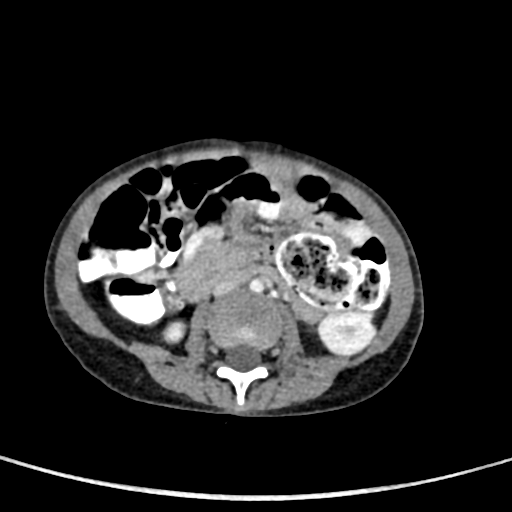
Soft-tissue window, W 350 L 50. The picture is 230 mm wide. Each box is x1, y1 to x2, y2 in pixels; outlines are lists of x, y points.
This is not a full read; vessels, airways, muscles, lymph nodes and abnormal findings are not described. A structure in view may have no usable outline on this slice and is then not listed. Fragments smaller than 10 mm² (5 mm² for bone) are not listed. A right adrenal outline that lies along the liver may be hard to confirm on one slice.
Pediatric CT, axial slice, male aged 2, with contrast.
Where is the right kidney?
At x1=162 y1=321 x2=187 y2=344.
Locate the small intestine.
Outline [210, 153, 248, 154, 291, 166, 301, 172, 292, 189, 304, 203, 318, 204, 339, 190, 352, 201, 370, 226, 372, 231, 357, 243, 336, 233, 299, 229, 284, 235, 275, 246, 273, 261, 281, 278, 301, 301, 324, 315, 316, 323, 296, 319, 278, 285, 261, 274, 241, 285, 232, 279, 222, 281, 201, 301, 186, 302, 173, 313, 167, 309, 156, 269, 156, 241, 147, 227, 150, 200, 127, 177, 142, 166].
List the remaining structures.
Large intestine: outline [126, 180, 148, 200, 145, 227, 154, 241, 155, 273, 165, 306, 163, 317, 153, 325, 140, 325, 121, 316, 110, 306, 104, 283, 100, 279, 82, 283, 76, 268, 76, 249, 94, 211, 108, 193]; outline [295, 232, 339, 236, 353, 245, 377, 234, 385, 243, 388, 254, 387, 299, 374, 310, 329, 313, 302, 300, 285, 281, 275, 261, 279, 244]; x1=294 y1=172 x2=331 y2=203
Left kidney: x1=318 y1=312 x2=375 y2=355
Skeleton: outline [221, 367, 227, 367, 242, 373, 248, 372, 255, 368, 263, 368, 265, 369, 266, 374, 263, 377, 259, 377, 252, 380, 248, 384, 243, 394, 243, 400, 240, 402, 238, 400, 238, 394, 234, 384, 229, 379, 222, 377, 218, 374, 218, 370]
Outer skin contour: outline [204, 138, 265, 140, 299, 149, 357, 177, 376, 191, 393, 210, 417, 259, 423, 291, 423, 320, 406, 364, 380, 391, 347, 407, 305, 415, 244, 417, 188, 411, 145, 403, 114, 391, 89, 373, 65, 346, 46, 310, 44, 270, 52, 238, 68, 208, 92, 182, 111, 169, 160, 148]